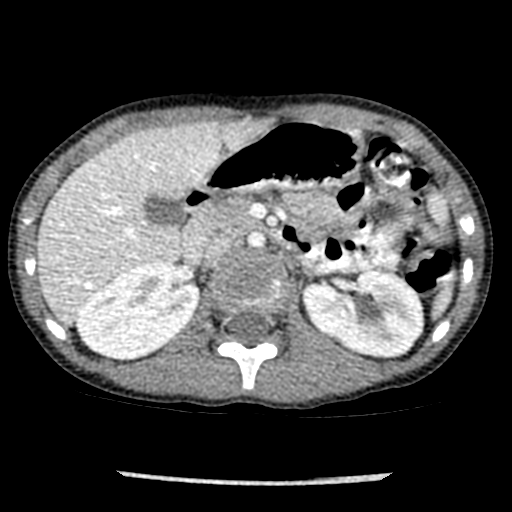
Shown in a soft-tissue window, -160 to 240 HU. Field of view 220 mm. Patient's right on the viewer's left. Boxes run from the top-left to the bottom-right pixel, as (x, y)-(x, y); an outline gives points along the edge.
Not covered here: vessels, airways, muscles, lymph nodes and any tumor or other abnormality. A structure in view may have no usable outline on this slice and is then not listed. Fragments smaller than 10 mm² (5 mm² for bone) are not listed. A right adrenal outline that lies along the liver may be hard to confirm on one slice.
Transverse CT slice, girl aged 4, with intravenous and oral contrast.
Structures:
| Organ or tissue | Where |
|---|---|
| Vertebral canal | (232, 311)-(267, 342) |
| Liver | outline (267, 116) (277, 117) (221, 158) (180, 198) (150, 194) (141, 201) (141, 213) (150, 224) (179, 226) (175, 261) (138, 265) (99, 287) (73, 321) (66, 323) (57, 319) (42, 292) (37, 257) (38, 234) (50, 199) (78, 167) (108, 146) (140, 130) |
| Gallbladder | (142, 196)-(187, 224) |
| Spleen | (429, 188)-(448, 221); (431, 280)-(452, 321) |
| Stomach | outline (284, 121) (320, 121) (354, 132) (363, 146) (359, 168) (343, 182) (311, 189) (266, 189) (222, 197) (205, 186) (205, 179) (219, 162) (274, 124) |
| Pancreas | (209, 198)-(248, 226) |
| Duodenum | (180, 188)-(211, 265) |
| Small bowel | outline (363, 163) (376, 185) (392, 199) (401, 221) (403, 237) (393, 266) (390, 269) (306, 274) (277, 237) (278, 228) (291, 218) (278, 194) (340, 186) (353, 179) |
| Large bowel | outline (374, 133) (394, 136) (413, 151) (429, 179) (426, 214) (438, 224) (449, 225) (453, 231) (459, 253) (457, 273) (434, 291) (416, 291) (401, 275) (399, 253) (406, 234) (404, 221) (396, 198) (380, 183) (364, 157) (364, 148) |
| Right kidney | outline (156, 262) (180, 266) (195, 280) (198, 302) (191, 316) (164, 344) (139, 357) (118, 359) (91, 349) (76, 325) (85, 304) (97, 291) (127, 271) |
| Left kidney | outline (370, 272) (399, 278) (419, 299) (421, 328) (413, 343) (400, 353) (374, 354) (341, 345) (324, 335) (314, 324) (304, 302) (303, 290) (311, 284) (342, 288) |
| Bone | (25, 259)-(35, 274); (48, 321)-(64, 338); outline (224, 342) (239, 343) (247, 349) (255, 348) (259, 344) (268, 343) (273, 344) (276, 347) (277, 351) (273, 357) (264, 359) (260, 363) (255, 373) (253, 386) (248, 389) (243, 386) (242, 371) (237, 361) (230, 356) (221, 355) (218, 351) (218, 348); (433, 322)-(449, 341); (459, 216)-(474, 234); (463, 259)-(472, 282) |
| Body surface (skin) | outline (194, 92) (321, 92) (358, 96) (416, 118) (456, 155) (473, 178) (484, 201) (491, 225) (493, 257) (483, 307) (469, 332) (438, 368) (402, 387) (314, 409) (254, 405) (210, 407) (155, 403) (114, 395) (73, 377) (46, 353) (19, 313) (6, 267) (12, 209) (23, 184) (49, 152) (100, 114) (135, 100) |